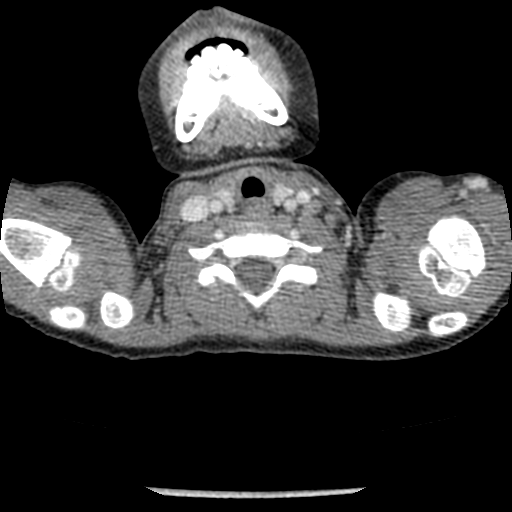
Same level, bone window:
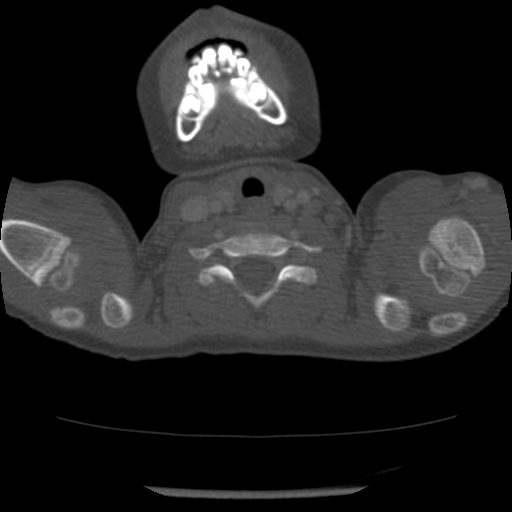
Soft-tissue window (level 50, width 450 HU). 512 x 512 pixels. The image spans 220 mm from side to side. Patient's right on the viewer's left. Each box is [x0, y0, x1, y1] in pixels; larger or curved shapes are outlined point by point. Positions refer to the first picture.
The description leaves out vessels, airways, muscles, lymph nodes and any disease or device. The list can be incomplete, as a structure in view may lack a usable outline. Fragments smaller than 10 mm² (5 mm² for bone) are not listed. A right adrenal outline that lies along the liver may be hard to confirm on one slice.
Axial CT image, male aged 5, with intravenous and oral contrast.
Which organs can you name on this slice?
Vertebral canal and esophagus.
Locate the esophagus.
At [241, 198, 271, 216].
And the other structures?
- Vertebral canal: [238, 259, 272, 289]
- Bone: outline 6,218 32,221 71,239 66,250 78,254 79,260 73,268 72,282 67,289 57,289 49,280 50,276 62,267 63,257 38,287 1,252 2,222; [50, 306, 84, 327]; [100, 292, 132, 327]; outline 220,44 226,44 232,50 238,49 256,67 260,77 279,98 287,117 282,124 270,123 223,92 194,137 183,142 176,136 176,113 188,78 186,72 192,65 192,59 200,57 204,48 216,48; outline 250,232 276,234 288,240 296,240 309,246 319,246 321,250 318,252 308,252 300,247 292,245 285,254 273,258 264,255 246,255 232,258 227,256 220,247 216,247 202,260 193,257 189,252 190,248 204,248 231,236 244,235; [198, 263, 236, 285]; outline 290,263 313,268 317,276 315,282 306,284 294,280 286,280 280,284 277,291 257,307 242,294 243,292 247,292 256,297 261,295 273,286 273,282 275,281 280,268; [374, 293, 409, 330]; outline 452,217 465,220 476,231 483,248 485,262 481,271 475,276 468,269 464,271 469,275 470,281 456,296 439,293 432,279 421,271 418,261 420,251 430,245 428,235 432,227 439,220; [429, 311, 466, 334]
- Body surface (skin): outline 211,7 226,8 271,25 300,46 311,67 317,91 319,132 313,162 342,195 357,198 382,179 407,171 473,173 489,178 498,186 510,206 507,211 511,233 510,299 490,322 447,349 400,360 364,361 266,353 202,353 129,359 97,353 51,337 7,309 1,302 0,227 4,211 1,205 17,185 54,181 86,184 112,199 137,226 142,227 152,221 164,191 165,175 152,150 140,110 140,75 151,54 175,28 193,14